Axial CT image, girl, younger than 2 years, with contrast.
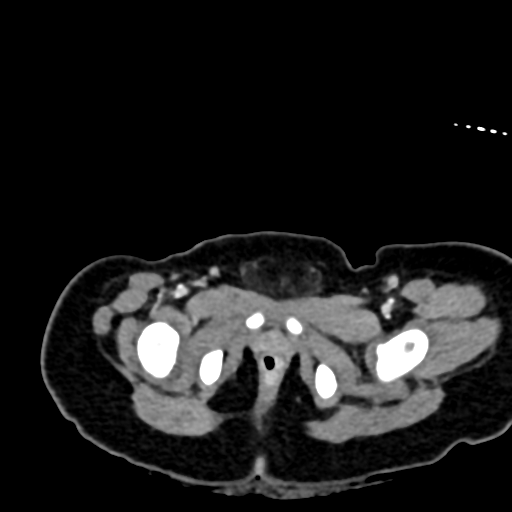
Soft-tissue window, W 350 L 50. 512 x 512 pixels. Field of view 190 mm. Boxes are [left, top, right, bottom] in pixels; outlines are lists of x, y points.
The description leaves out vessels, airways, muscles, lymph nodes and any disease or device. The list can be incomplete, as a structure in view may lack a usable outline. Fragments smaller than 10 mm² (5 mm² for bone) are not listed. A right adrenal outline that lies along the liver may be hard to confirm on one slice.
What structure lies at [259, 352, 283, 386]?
Rectum.
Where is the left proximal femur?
Outline 408,330 418,330 425,334 427,338 427,349 425,354 417,364 385,381 377,372 377,348 379,345 385,344.
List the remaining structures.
Right proximal femur: outline 155,322 167,324 179,335 174,363 170,371 164,376 156,376 149,373 144,369 138,358 137,344 140,335 146,326
Other bones: [200, 350, 222, 384]; [246, 313, 263, 328]; [287, 318, 301, 333]; [315, 364, 336, 398]
Skin surface: outline 265,230 297,232 328,240 338,246 354,266 367,264 382,248 406,242 463,240 510,252 510,433 480,443 460,443 432,463 403,463 369,477 310,486 275,483 264,477 252,477 240,483 192,483 163,471 140,469 81,435 52,400 40,367 44,329 52,307 68,281 87,264 106,256 162,256 216,236